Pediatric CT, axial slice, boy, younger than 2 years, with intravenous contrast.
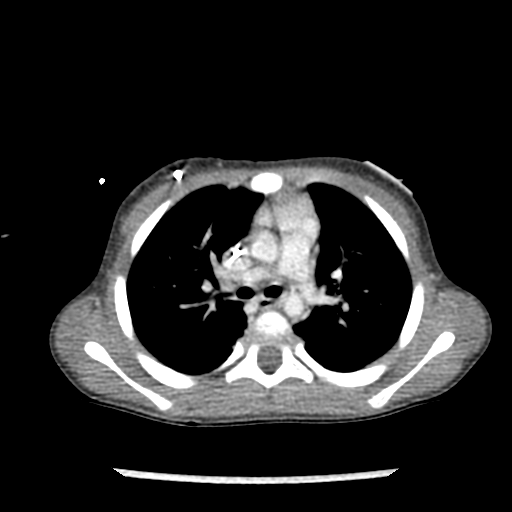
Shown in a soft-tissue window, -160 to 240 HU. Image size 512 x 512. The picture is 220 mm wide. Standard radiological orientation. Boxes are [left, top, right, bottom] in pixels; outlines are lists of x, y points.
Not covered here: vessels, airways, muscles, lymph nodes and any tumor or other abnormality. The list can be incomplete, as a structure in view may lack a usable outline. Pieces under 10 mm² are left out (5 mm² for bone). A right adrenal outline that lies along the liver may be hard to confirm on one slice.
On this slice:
The right lung is at outline 211,186 222,186 228,190 242,188 260,197 246,232 219,258 210,253 210,272 214,280 206,277 200,284 203,294 200,302 207,306 209,312 215,308 218,298 238,301 245,316 245,326 231,345 229,354 218,365 206,371 188,373 160,360 140,340 130,312 127,283 134,260 161,219 190,194. The heart is at outline 296,189 309,196 318,225 316,262 311,274 304,281 291,279 260,264 253,258 249,246 250,229 258,209 271,196. The esophagus is at [256, 298, 282, 310]. Spinal canal at [259, 346, 280, 372]. Left lung: outline 315,184 338,188 364,206 391,238 409,275 409,305 397,337 380,355 350,371 331,369 316,360 295,330 316,310 334,314 341,324 344,323 342,315 350,310 344,294 337,291 343,277 342,267 339,265 329,273 329,282 319,282 316,275 321,252 321,221 311,194 311,187. Bones: outline 89,341 93,341 99,344 107,352 113,362 128,378 167,400 171,403 171,405 166,409 161,409 147,396 130,385 109,366 90,356 84,349 84,346; [114, 277, 131, 338]; outline 167,201 169,201 169,204 166,209 150,230 138,249 132,254 132,241 136,232 147,218 157,208; outline 138,354 147,356 159,364 188,377 193,382 193,384 185,388 175,388 162,383 143,367 138,358; [222, 342, 243, 367]; outline 253,344 258,347 256,354 257,366 266,375 273,374 282,364 282,348 283,346 287,346 293,357 311,373 311,381 308,382 300,377 289,376 269,387 266,387 251,377 239,377 228,382 226,380 226,374 245,358 248,349; [251, 173, 281, 193]; [256, 312, 288, 335]; outline 299,343 302,345 305,352 315,362 324,369 331,372 351,373 377,365 383,365 385,368 376,379 367,384 353,387 340,386 318,375 295,353 295,347; outline 366,196 377,203 397,224 406,242 407,256 400,249 387,228 370,207 365,199; outline 445,331 451,332 454,336 451,345 447,349 436,354 423,364 409,379 393,392 385,403 378,407 372,406 368,400 407,375 422,360 439,335; outline 419,284 423,289 422,312 414,334 411,339 403,347 401,347 400,338 402,330 410,309 414,290 416,286. Skin surface: outline 320,156 368,162 401,181 423,214 441,266 485,309 490,323 488,342 474,365 455,385 426,403 372,419 214,427 165,423 113,409 91,400 70,382 52,353 50,333 53,323 95,274 116,213 137,185 163,166 185,158 271,160.